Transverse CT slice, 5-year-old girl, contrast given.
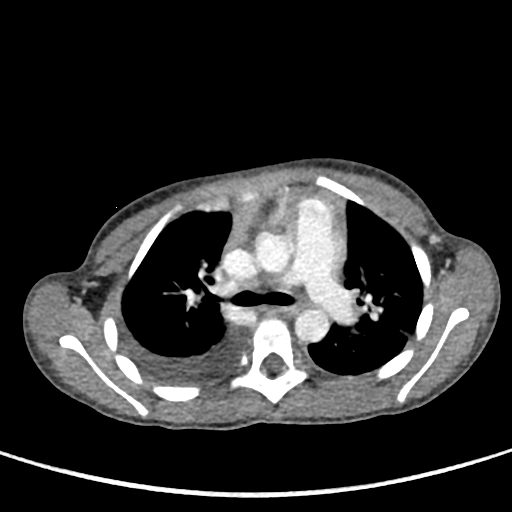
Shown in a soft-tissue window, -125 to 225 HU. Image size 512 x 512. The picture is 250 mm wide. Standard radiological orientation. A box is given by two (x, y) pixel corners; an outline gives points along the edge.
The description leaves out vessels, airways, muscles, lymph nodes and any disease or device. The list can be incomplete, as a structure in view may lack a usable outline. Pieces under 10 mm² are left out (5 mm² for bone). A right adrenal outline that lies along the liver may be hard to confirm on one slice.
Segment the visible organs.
| Label | Position |
|---|---|
| Right lung | outline (190, 212) (224, 214) (229, 223) (227, 236) (217, 259) (210, 262) (201, 257) (196, 262) (195, 275) (200, 284) (197, 290) (193, 287) (183, 289) (173, 280) (177, 289) (161, 294) (184, 296) (182, 305) (186, 314) (192, 308) (196, 310) (205, 299) (209, 300) (217, 308) (223, 331) (203, 351) (160, 353) (143, 344) (130, 328) (124, 315) (124, 293) (163, 230) |
| Thymus | outline (265, 193) (267, 194) (267, 198) (259, 212) (250, 236) (243, 243) (228, 251) (225, 251) (224, 250) (234, 227) (234, 211) (245, 202) |
| Heart | outline (296, 187) (330, 192) (341, 200) (343, 206) (343, 271) (335, 289) (321, 298) (301, 297) (275, 286) (261, 272) (254, 254) (254, 235) (262, 220) (280, 198) |
| Spinal canal | (264, 354)-(282, 371) |
| Esophagus | (275, 306)-(298, 319) |
| Left lung | outline (350, 204) (368, 210) (405, 243) (421, 282) (421, 304) (411, 330) (398, 323) (394, 325) (405, 342) (392, 357) (366, 371) (336, 373) (319, 365) (310, 354) (309, 347) (322, 344) (334, 326) (348, 338) (365, 336) (358, 328) (362, 320) (366, 317) (370, 322) (379, 322) (385, 317) (386, 298) (403, 297) (396, 290) (383, 293) (376, 302) (368, 288) (366, 270) (359, 263) (359, 283) (347, 285) (350, 276) (346, 267) (351, 261) |
| Skeleton | outline (65, 335) (71, 335) (76, 338) (100, 371) (122, 391) (139, 402) (147, 412) (144, 415) (142, 415) (129, 401) (109, 386) (79, 352) (71, 348) (63, 347) (60, 344) (59, 340) (62, 336); (104, 318)-(117, 350); (115, 355)-(141, 383); outline (167, 214) (169, 214) (169, 216) (153, 237) (144, 256) (130, 275) (129, 272) (132, 263) (146, 236) (156, 224); outline (156, 387) (191, 387) (197, 389) (197, 394) (187, 400) (172, 401) (157, 394) (154, 391) (154, 388); outline (269, 320) (278, 320) (285, 326) (290, 339) (293, 368) (305, 374) (305, 377) (300, 382) (291, 387) (275, 402) (256, 389) (242, 385) (233, 385) (237, 378) (245, 376) (250, 371) (253, 362) (254, 336) (260, 324) with a hole (271, 351) (279, 354) (290, 368) (282, 376) (274, 380) (262, 375) (258, 369) (262, 359); outline (319, 177) (324, 177) (345, 187) (355, 194) (362, 201) (362, 203) (347, 198) (317, 183); outline (407, 350) (411, 350) (412, 355) (409, 361) (400, 370) (387, 377) (379, 376) (380, 370) (388, 362); outline (458, 308) (465, 308) (468, 311) (468, 316) (465, 319) (456, 323) (448, 332) (433, 361) (409, 389) (404, 399) (400, 401) (398, 399) (398, 394) (402, 388) (428, 361) (446, 328) (452, 312); (412, 246)-(430, 285); (417, 304)-(432, 339) |
| Outer skin contour | outline (320, 157) (362, 162) (392, 174) (423, 200) (443, 226) (478, 245) (490, 258) (500, 294) (495, 325) (473, 364) (445, 391) (410, 411) (364, 421) (327, 425) (256, 425) (225, 431) (202, 431) (140, 426) (112, 419) (68, 396) (40, 371) (24, 336) (23, 310) (27, 296) (42, 278) (78, 264) (98, 231) (117, 211) (152, 190) (180, 180) |